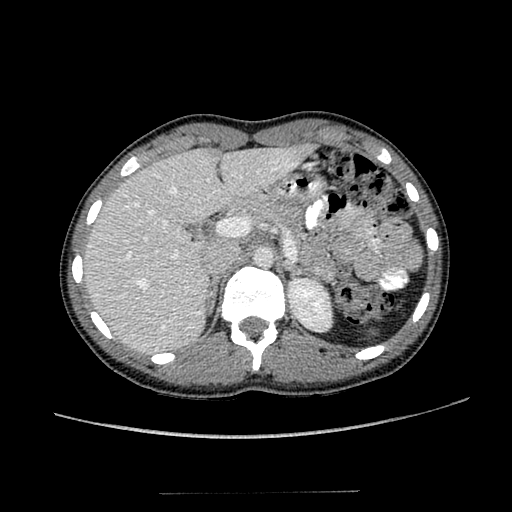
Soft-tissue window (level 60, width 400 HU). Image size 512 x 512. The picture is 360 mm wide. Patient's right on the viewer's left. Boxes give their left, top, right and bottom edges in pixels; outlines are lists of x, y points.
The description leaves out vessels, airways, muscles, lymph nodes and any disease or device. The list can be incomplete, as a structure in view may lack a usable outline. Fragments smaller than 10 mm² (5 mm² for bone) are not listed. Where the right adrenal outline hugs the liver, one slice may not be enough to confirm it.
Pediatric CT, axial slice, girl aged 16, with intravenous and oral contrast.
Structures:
Liver: outline (309, 142) (314, 142) (314, 147) (279, 177) (235, 195) (223, 205) (183, 225) (207, 276) (204, 321) (199, 335) (183, 347) (156, 352) (142, 351) (122, 342) (92, 303) (84, 272) (90, 233) (111, 194) (142, 169) (189, 150) (214, 148) (231, 152)
Gallbladder: outline (203, 219) (208, 219) (214, 223) (217, 233) (215, 237) (195, 239) (192, 236) (187, 225) (189, 223) (198, 222)
Right adrenal: left=208, top=282, right=217, bottom=315
Vertebral canal: outline (252, 315) (257, 316) (264, 321) (263, 330) (257, 335) (249, 334) (246, 332) (243, 326) (244, 320)
Stomach: outline (294, 172) (311, 172) (319, 175) (324, 180) (323, 188) (314, 197) (300, 202) (280, 202) (259, 198) (253, 195) (262, 188) (273, 184)
Pancreas: outline (268, 204) (290, 205) (298, 208) (301, 211) (301, 229) (299, 237) (296, 237) (290, 226) (265, 214) (262, 211) (262, 208)
Left kidney: outline (293, 278) (312, 278) (327, 288) (331, 297) (333, 310) (333, 321) (328, 331) (312, 331) (305, 327) (293, 314) (288, 301) (287, 291) (288, 281)
Small bowel: outline (328, 191) (343, 192) (368, 212) (380, 217) (394, 216) (411, 226) (424, 258) (420, 268) (409, 274) (404, 287) (386, 289) (355, 275) (342, 273) (327, 282) (302, 269) (299, 255) (309, 234) (304, 213) (313, 200)
Large bowel: outline (326, 145) (350, 148) (382, 167) (399, 188) (398, 203) (382, 211) (369, 210) (358, 204) (331, 178) (314, 157); outline (343, 277) (403, 295) (398, 305) (385, 317) (359, 326) (348, 325) (342, 319) (334, 303) (336, 286)
Bone: outline (77, 255) (82, 259) (82, 277) (78, 282) (74, 279) (72, 273) (72, 263); outline (97, 200) (99, 200) (102, 204) (96, 218) (89, 224) (87, 223) (87, 213) (93, 203); outline (92, 312) (96, 312) (107, 326) (112, 336) (110, 338) (106, 337) (92, 321); outline (132, 157) (136, 159) (139, 166) (131, 173) (127, 175) (122, 175) (121, 170) (123, 166); outline (157, 353) (171, 353) (174, 355) (174, 358) (167, 363) (157, 364) (151, 359) (152, 356); outline (246, 266) (271, 272) (281, 282) (284, 296) (283, 315) (273, 321) (277, 331) (276, 337) (265, 347) (256, 370) (252, 367) (251, 352) (245, 346) (232, 340) (232, 323) (224, 318) (221, 310) (228, 281) (237, 271) with a hole (249, 315) (256, 315) (270, 323) (263, 332) (264, 337) (256, 344) (247, 340) (238, 328) (238, 323); outline (378, 345) (383, 346) (384, 349) (380, 354) (375, 357) (368, 359) (360, 359) (356, 357) (356, 354) (363, 349); left=377, top=149, right=391, bottom=163; left=405, top=182, right=418, bottom=201; outline (425, 293) (429, 295) (428, 304) (421, 316) (416, 321) (414, 321) (412, 318) (413, 314) (418, 303); outline (429, 228) (434, 230) (437, 235) (438, 245) (435, 250) (431, 249) (427, 244) (426, 232)
Body surface (skin): outline (306, 110) (339, 114) (379, 133) (416, 168) (435, 198) (447, 231) (449, 273) (441, 310) (424, 343) (390, 375) (328, 395) (286, 397) (256, 391) (215, 399) (186, 399) (153, 392) (114, 372) (97, 357) (74, 327) (60, 288) (64, 240) (87, 189) (127, 146) (176, 118) (215, 114) (240, 120) (264, 120)